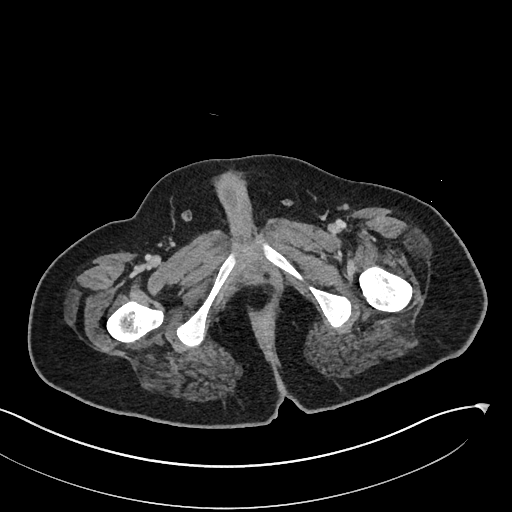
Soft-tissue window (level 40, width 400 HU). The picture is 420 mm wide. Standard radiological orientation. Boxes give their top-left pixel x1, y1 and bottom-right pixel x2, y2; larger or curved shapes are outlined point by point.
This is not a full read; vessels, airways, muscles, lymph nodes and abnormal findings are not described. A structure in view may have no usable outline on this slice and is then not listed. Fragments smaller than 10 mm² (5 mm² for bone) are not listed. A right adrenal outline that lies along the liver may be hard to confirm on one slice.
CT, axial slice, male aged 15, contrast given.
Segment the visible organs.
[{"structure": "right proximal femur", "location": ["outline [131, 301, 134, 301, 142, 306, 158, 310, 162, 312, 163, 316, 161, 323, 157, 327, 146, 332, 133, 341, 123, 342, 110, 334, 106, 323, 113, 313, 124, 304]"], "area": "10.7 cm²"},
{"structure": "left proximal femur", "location": ["outline [371, 267, 377, 267, 389, 272, 404, 280, 411, 286, 411, 296, 403, 308, 397, 311, 387, 311, 378, 309, 368, 302, 363, 294, 359, 277, 365, 270]"], "area": "11.6 cm²"},
{"structure": "other bones", "location": ["outline [230, 256, 233, 258, 234, 264, 209, 306, 205, 317, 202, 339, 196, 345, 187, 345, 178, 337, 177, 330, 203, 305, 214, 286, 220, 268]", "outline [265, 245, 269, 246, 284, 257, 300, 275, 301, 278, 296, 277, 270, 261, 266, 256, 266, 251, 264, 248]", "outline [311, 287, 329, 294, 343, 296, 351, 306, 349, 317, 341, 325, 337, 327, 333, 326, 324, 314, 318, 301, 312, 293, 310, 289]"]},
{"structure": "skin surface", "location": ["outline [260, 154, 296, 158, 347, 180, 404, 192, 434, 208, 466, 247, 485, 288, 485, 314, 467, 348, 424, 373, 335, 409, 311, 413, 286, 401, 269, 422, 254, 427, 179, 427, 119, 415, 93, 407, 46, 383, 30, 358, 28, 320, 36, 287, 52, 262, 93, 230, 131, 216, 152, 187, 170, 172, 204, 160]"]}]